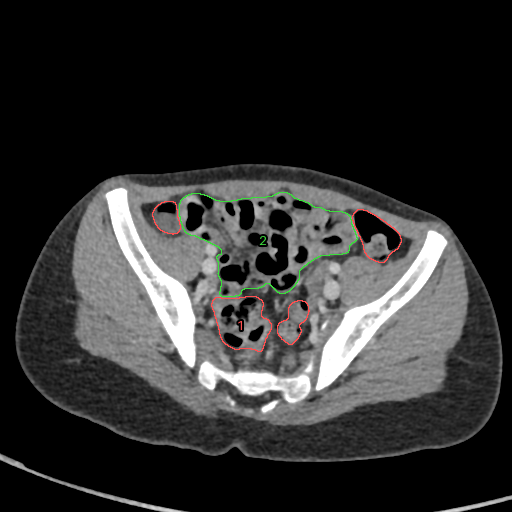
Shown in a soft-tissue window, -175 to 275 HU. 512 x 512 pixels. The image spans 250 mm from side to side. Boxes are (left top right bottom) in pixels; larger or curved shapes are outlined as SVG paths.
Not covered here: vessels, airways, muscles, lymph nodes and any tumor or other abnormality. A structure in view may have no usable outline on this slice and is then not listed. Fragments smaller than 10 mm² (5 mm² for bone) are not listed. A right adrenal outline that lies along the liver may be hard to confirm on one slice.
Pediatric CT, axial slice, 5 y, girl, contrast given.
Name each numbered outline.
1: large intestine
2: small intestine
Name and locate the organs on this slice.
- Small intestine: outline M278 192H287L315 207L347 213L357 239L349 246L348 252L321 255L305 265L299 271L295 285L285 293L277 292L266 283L258 288H245L239 295L221 296L216 258L221 250L184 231L179 216L180 200L191 193L230 201L271 196Z
- Large intestine: (152 201 180 234); outline M245 296H256L262 300L261 315L271 323V329L261 351L250 348L234 349L225 344L219 334L211 306L212 300L215 297L238 298Z; outline M297 300L305 301L308 305L309 311L306 319L299 325L301 332L298 338L292 344H288L278 335L277 325L279 322L285 320L288 317L289 305Z; (352 209 401 262)
- Rectum: (235 350 257 360)
- Bones: outline M116 188L126 190L133 224L151 259L164 273L177 280L187 292L195 318V359L192 366L186 363L174 345L144 285L119 246L105 196Z; outline M205 361L215 368L231 374L239 372L268 373L277 378H296L305 374L309 378V391L302 398L294 402H289L280 389H266L259 393L252 394L242 391L236 385L219 375L215 379L213 388L209 389L199 379L200 367Z; (262 401 276 412); outline M430 230L442 235L446 244L425 283L380 325L342 372L326 386L316 389L323 348L340 325L345 313L353 307L380 298L391 289L417 257Z
- Skin surface: outline M242 163L304 167L345 178L428 212L454 232L489 294L502 349L497 401L489 418L475 434L455 445L396 457L337 463H288L239 453L210 455L135 441L60 409L38 392L18 359L16 319L30 272L50 234L66 213L92 188L115 176Z